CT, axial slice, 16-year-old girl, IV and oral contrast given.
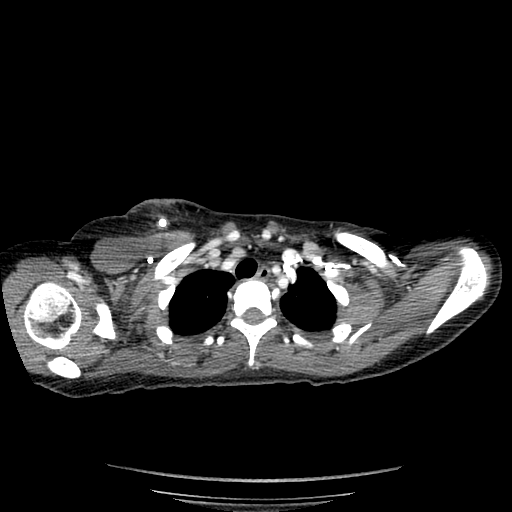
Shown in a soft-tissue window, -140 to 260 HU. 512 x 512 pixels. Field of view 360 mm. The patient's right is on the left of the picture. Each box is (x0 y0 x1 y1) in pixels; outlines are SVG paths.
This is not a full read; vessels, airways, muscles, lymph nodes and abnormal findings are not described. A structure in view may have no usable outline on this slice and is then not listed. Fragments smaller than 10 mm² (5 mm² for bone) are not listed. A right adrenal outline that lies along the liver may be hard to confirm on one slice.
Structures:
- Right breast: (127 198 202 218)
- Right lung: outline M201 270L226 272L233 277L232 284L225 292V309L220 318L206 329L196 333H179L170 324V302L182 281L187 276Z
- Vertebral canal: (243 308 262 323)
- Esophagus: (256 266 270 279)
- Left lung: outline M301 266H308L315 270L335 299L337 307L336 318L329 329L318 332L305 331L289 322L280 310V298L288 286L296 280V271Z
- Bone: outline M49 282L64 288L82 313L78 330L61 349H52L35 341L27 332L24 324V312L32 293L40 285Z; (48 356 79 377); (94 304 115 338); outline M189 245L191 246L190 250L187 255L176 266L173 272L161 276H158L156 274V268L158 264L170 253L184 246Z; (157 326 171 343); outline M170 286H174L175 288L166 306L162 309L158 306V295L161 291L165 290Z; outline M250 279L263 282L271 292L274 289H277L278 291L276 297L270 300L271 311L268 315L264 314L256 307H250L240 316L250 325L259 324L267 318H272L276 322V324L259 339L251 364L249 363L250 347L247 338L230 323L236 317L233 309L236 289L240 284Z; (294 335 304 344); outline M328 280H333L345 289L349 298V301L346 305L339 302L330 290L327 284Z; outline M341 323H346L349 325L350 336L367 324L369 326L353 342L349 341L348 336L343 341L337 342L334 340V328Z; outline M342 233H348L359 236L375 244L381 250L380 254L384 259L385 264L382 265L378 263H372L362 255L344 245L338 238V236Z; outline M463 248L474 250L481 259L487 276L485 287L481 295L468 306L444 321L432 331H429L428 328L430 324L458 282L464 266V257L461 253Z
- Body surface (skin): outline M154 198L188 200L213 210L237 214H273L348 222L397 236L452 228L473 230L487 238L496 249L501 262V284L490 307L447 345L400 369L366 379L321 385L268 383L161 387L88 397L62 395L38 384L20 355L1 296V250L32 240H65L93 220L121 214L140 202Z